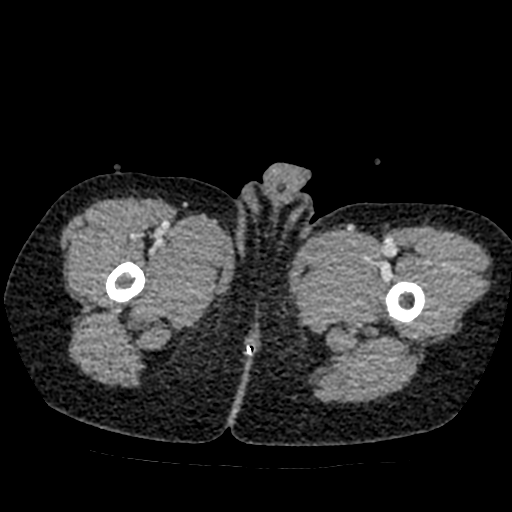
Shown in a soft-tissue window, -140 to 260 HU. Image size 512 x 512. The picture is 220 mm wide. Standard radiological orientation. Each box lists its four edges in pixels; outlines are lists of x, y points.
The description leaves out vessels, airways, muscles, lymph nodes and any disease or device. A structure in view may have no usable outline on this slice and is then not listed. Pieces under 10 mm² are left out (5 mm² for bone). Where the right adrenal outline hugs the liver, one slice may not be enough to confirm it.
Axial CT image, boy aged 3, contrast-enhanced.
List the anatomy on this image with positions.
The gonad is at left=243, top=186, right=258, bottom=211. Bone at outline (127, 261) (135, 264) (143, 272) (145, 281) (144, 286) (138, 293) (128, 300) (120, 302) (112, 299) (108, 295) (105, 288) (105, 283) (107, 277) (111, 272) (120, 264); outline (402, 281) (416, 284) (421, 288) (424, 294) (424, 305) (421, 311) (409, 322) (403, 322) (392, 317) (389, 314) (385, 301) (385, 298) (391, 288). The body surface (skin) is at outline (282, 164) (295, 166) (304, 173) (313, 201) (324, 210) (368, 202) (444, 204) (471, 210) (510, 233) (510, 304) (483, 371) (458, 410) (443, 424) (429, 431) (397, 439) (356, 445) (290, 447) (257, 445) (232, 437) (198, 443) (142, 439) (94, 427) (51, 405) (22, 358) (4, 309) (2, 291) (24, 243) (52, 204) (77, 184) (107, 172) (131, 171) (185, 177) (235, 190).